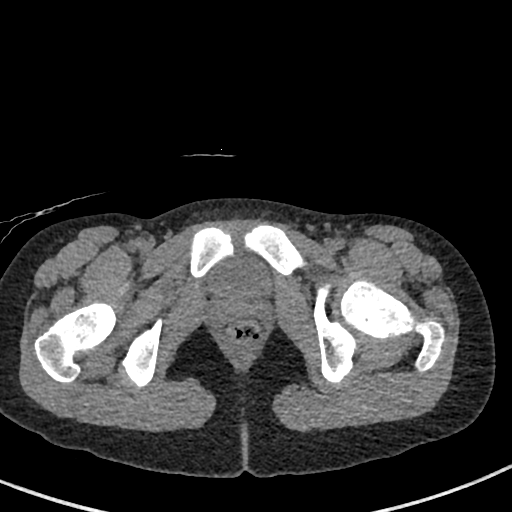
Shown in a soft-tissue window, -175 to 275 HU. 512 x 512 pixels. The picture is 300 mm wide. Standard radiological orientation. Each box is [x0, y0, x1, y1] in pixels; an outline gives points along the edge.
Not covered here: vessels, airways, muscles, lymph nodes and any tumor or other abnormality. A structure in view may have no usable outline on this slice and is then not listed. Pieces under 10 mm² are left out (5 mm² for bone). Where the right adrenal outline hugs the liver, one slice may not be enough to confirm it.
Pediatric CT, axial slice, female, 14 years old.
Anatomy:
[{"structure": "bladder", "location": ["[206, 255, 272, 297]"], "area": "area 8.4 cm²"},
{"structure": "rectum", "location": ["[222, 317, 262, 358]"], "area": "area 4.4 cm²"},
{"structure": "uterus with cervix", "location": ["[214, 299, 271, 319]"], "area": "area 3.6 cm²"},
{"structure": "upper right femur", "location": ["outline 97,302 107,303 113,308 116,315 115,326 97,345 74,353 73,360 80,368 75,379 70,382 57,381 42,367 34,350 34,343 59,318"], "area": "area 12.9 cm²"},
{"structure": "upper left femur", "location": ["outline 358,280 367,281 399,300 409,309 413,320 417,322 433,320 441,325 445,333 443,348 430,368 426,371 418,371 414,367 424,341 420,333 410,331 402,335 377,338 354,327 342,316 340,313 342,295 353,282"], "area": "area 14.2 cm²"},
{"structure": "remaining bones", "location": ["outline 158,320 161,320 161,328 154,372 151,379 146,384 138,386 130,378 122,362 134,340 144,332 150,330", "[191, 227, 233, 277]", "outline 261,225 272,226 280,229 300,255 302,264 295,267 290,273 285,275 279,272 261,254 247,246 245,236 254,228", "outline 326,286 327,293 323,303 325,316 331,323 337,322 355,341 355,347 351,356 352,366 338,382 329,381 324,377 321,371 321,352 314,319 314,309 318,291"]},
{"structure": "body surface (skin)", "location": ["outline 213,198 272,200 334,214 399,216 419,222 445,238 474,273 487,303 493,331 493,384 477,417 453,435 393,457 334,471 278,477 192,477 147,471 58,447 2,417 0,277 22,246 45,226 59,220 106,213 150,217 184,204"]}]